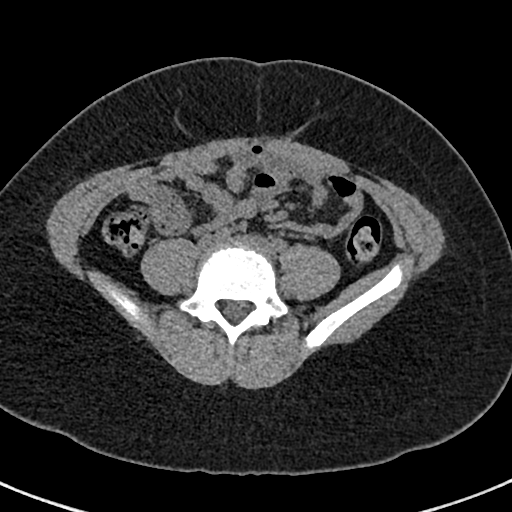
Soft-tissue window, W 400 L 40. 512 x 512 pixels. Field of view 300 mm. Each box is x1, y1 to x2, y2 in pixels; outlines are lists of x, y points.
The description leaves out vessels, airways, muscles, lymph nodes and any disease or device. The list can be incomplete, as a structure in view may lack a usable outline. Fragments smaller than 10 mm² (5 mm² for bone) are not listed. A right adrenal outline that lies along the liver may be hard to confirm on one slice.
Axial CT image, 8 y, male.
On this slice:
The large bowel is at x1=102 y1=203 x2=150 y2=257; x1=345 y1=214 x2=382 y2=268. Small bowel at outline [254, 143, 298, 164, 350, 178, 361, 190, 363, 207, 338, 234, 330, 238, 294, 231, 279, 222, 267, 222, 258, 214, 237, 218, 225, 227, 188, 237, 159, 234, 153, 224, 150, 206, 126, 195, 133, 185, 160, 171, 181, 164, 213, 160]. Bone: x1=113 y1=293 x2=135 y2=314; outline [228, 248, 253, 251, 265, 259, 273, 272, 275, 292, 287, 309, 278, 316, 270, 315, 266, 324, 251, 325, 233, 343, 216, 321, 202, 321, 180, 306, 195, 293, 200, 273, 212, 255] with a hole [220, 298, 251, 300, 256, 308, 238, 325, 232, 326, 214, 306, 214, 302]; outline [395, 266, 398, 266, 401, 272, 400, 281, 397, 286, 365, 305, 344, 320, 319, 345, 310, 347, 307, 344, 306, 338, 321, 321, 371, 289]. The body surface (skin) is at outline [219, 56, 255, 61, 304, 60, 341, 70, 376, 85, 423, 116, 454, 147, 477, 178, 510, 236, 511, 377, 510, 383, 488, 410, 459, 434, 438, 445, 371, 467, 313, 475, 217, 475, 155, 469, 107, 457, 1, 411, 1, 186, 62, 126, 101, 96, 153, 70].